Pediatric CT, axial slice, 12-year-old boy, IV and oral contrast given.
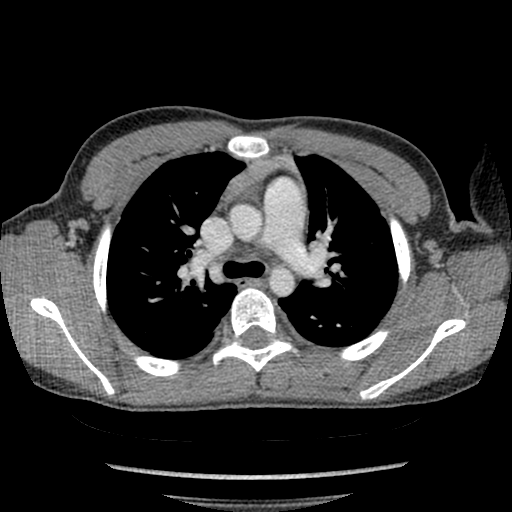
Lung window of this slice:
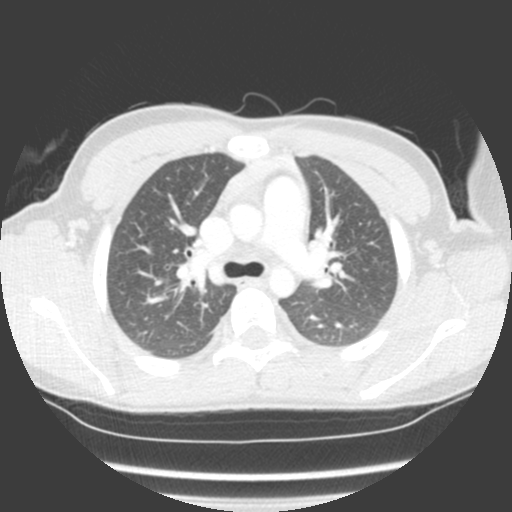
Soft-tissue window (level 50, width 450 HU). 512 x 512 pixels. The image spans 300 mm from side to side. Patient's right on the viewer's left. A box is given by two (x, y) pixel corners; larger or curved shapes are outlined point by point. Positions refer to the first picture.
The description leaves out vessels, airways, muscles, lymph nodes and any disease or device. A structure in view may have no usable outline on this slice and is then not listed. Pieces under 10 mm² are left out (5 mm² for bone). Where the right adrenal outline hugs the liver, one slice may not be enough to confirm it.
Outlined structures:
- Spinal canal: (243, 326)-(267, 348)
- Right lung: outline (215, 152) (226, 154) (243, 167) (227, 181) (214, 207) (197, 228) (169, 219) (186, 236) (195, 237) (183, 251) (184, 261) (177, 265) (175, 275) (179, 285) (173, 293) (181, 293) (193, 286) (204, 294) (207, 278) (216, 286) (232, 284) (235, 294) (210, 332) (210, 339) (199, 350) (184, 357) (161, 357) (133, 341) (112, 314) (107, 283) (110, 245) (126, 207) (161, 166) (185, 156) with a hole (172, 200) (180, 212) (179, 218) (171, 207) with a hole (164, 293) (167, 297) (161, 302) (149, 304) (146, 301) (148, 296); 57.4 cm²
- Left lung: outline (307, 156) (319, 156) (340, 168) (372, 200) (387, 225) (395, 255) (397, 284) (389, 307) (365, 336) (344, 345) (323, 345) (308, 339) (298, 331) (279, 303) (302, 282) (318, 289) (328, 288) (338, 280) (337, 276) (347, 277) (341, 263) (335, 260) (342, 254) (330, 248) (338, 218) (332, 219) (327, 213) (324, 229) (318, 228) (313, 238) (308, 237) (310, 198) (296, 162) (297, 158); 43.0 cm²
- Thymus: outline (282, 153) (291, 154) (293, 163) (303, 181) (305, 192) (301, 191) (300, 183) (295, 176) (279, 167) (269, 173) (263, 180) (251, 184) (236, 196) (224, 211) (217, 210) (218, 204) (232, 179) (256, 161) (268, 156); 5.5 cm²
- Esophagus: (237, 279)-(262, 287)
- Bones: outline (42, 297) (51, 301) (57, 307) (70, 336) (89, 362) (107, 379) (113, 389) (113, 393) (108, 393) (106, 391) (99, 377) (89, 368) (72, 347) (59, 324) (55, 320) (39, 314) (32, 308) (30, 305) (32, 299); (93, 229)-(109, 309); (136, 356)-(178, 376); outline (274, 341) (285, 342) (289, 344) (291, 347) (288, 350) (273, 356) (258, 370) (256, 370) (246, 361) (235, 356) (225, 356) (219, 359) (216, 363) (214, 363) (214, 355) (226, 346) (231, 345) (234, 342) (236, 342) (241, 347) (256, 350) (267, 347); (228, 136)-(268, 157); (231, 288)-(275, 336); outline (380, 331) (387, 333) (379, 346) (371, 353) (356, 360) (348, 360) (342, 357) (342, 353) (347, 348); outline (450, 319) (461, 319) (465, 322) (465, 325) (460, 330) (438, 341) (431, 351) (415, 367) (389, 385) (376, 396) (365, 398) (361, 396) (360, 392) (367, 390) (372, 386) (401, 373) (409, 367) (430, 345) (434, 334) (440, 325); outline (392, 220) (396, 221) (401, 228) (406, 239) (409, 251) (410, 270) (405, 280) (401, 275) (396, 256) (391, 231)
- Skin surface: outline (164, 105) (198, 106) (243, 118) (326, 116) (378, 126) (407, 140) (429, 160) (451, 206) (459, 214) (468, 209) (469, 184) (475, 168) (482, 160) (487, 160) (497, 174) (510, 214) (510, 299) (491, 355) (476, 382) (456, 395) (419, 405) (377, 409) (250, 407) (202, 411) (127, 411) (56, 395) (37, 384) (20, 355) (1, 300) (1, 224) (49, 197) (61, 183) (80, 147) (101, 126) (124, 114)